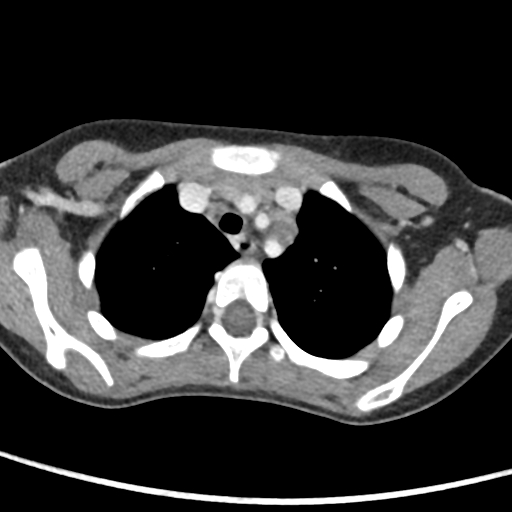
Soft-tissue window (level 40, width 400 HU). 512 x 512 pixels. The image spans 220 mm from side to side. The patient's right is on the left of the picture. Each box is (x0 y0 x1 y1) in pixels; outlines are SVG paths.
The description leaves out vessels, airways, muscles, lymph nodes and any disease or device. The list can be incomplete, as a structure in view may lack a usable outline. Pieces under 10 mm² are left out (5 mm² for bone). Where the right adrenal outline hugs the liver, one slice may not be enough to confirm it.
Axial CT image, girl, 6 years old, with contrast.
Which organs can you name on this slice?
Right lung, thymus, spinal canal, esophagus and left lung.
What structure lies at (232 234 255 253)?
Esophagus.
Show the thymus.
Outline M231 178H248L263 182L268 185L273 192L272 201L269 203L264 202L257 193L248 190L240 191L228 197L222 195L217 191L215 185L222 180Z.
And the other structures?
Right lung: outline M168 186L173 188L179 207L189 214L202 216L227 241L236 256L213 273L201 310L190 325L168 337H146L117 327L104 314L96 281V262L100 251L120 225L146 199Z
Spinal canal: outline M234 303H244L249 306L253 312V325L245 331H233L229 329L225 324L224 314L227 308Z
Left lung: outline M309 194L334 202L354 218L371 235L385 259L389 285L387 318L370 341L341 357L315 355L303 349L288 334L278 317L270 282L264 272L266 261L279 258L296 242L301 231L298 217Z
Bones: outline M29 248H35L40 255L46 275L47 305L53 318L67 334L85 344L101 358L112 379L111 385L106 382L96 367L83 354L73 348H66L63 351L64 367L57 368L49 362L46 355L45 334L35 313L29 287L13 268L16 255Z; (79 253 94 287); (88 311 115 339); outline M155 172H157L163 178V183L160 186L155 187L142 194L135 200L132 206L122 214V210L126 200Z; outline M194 327H197V331L186 348L181 351H177L173 354L160 357L140 355L137 352L143 346L173 338Z; outline M214 323L219 324L229 336L236 339L248 338L258 326L264 328L267 332L266 340L251 351L240 363L237 371V381H232L230 379V362L228 356L209 332V329Z; outline M228 147L263 149L269 153H275L277 157L274 160L275 164L273 168L266 172L254 174L228 170L217 166L214 163L212 157L215 149Z; outline M235 265H253L261 272L265 281L267 294V306L264 311H258L251 304L242 288L239 291L240 295L224 306L220 307L216 303L215 296L219 281L216 275L218 273H224L230 267Z; outline M274 321L294 344L312 356L327 360H360L366 362L367 366L355 375L346 378H336L317 369L296 363L290 358L285 350L282 357L277 360L271 352L274 348H283L272 329V323Z; (320 181 350 209); outline M460 291H465L471 296L472 300L470 304L453 316L446 324L433 347L403 385L400 394L387 403L366 410L360 409L357 403L363 396L369 391L386 384L399 376L425 349L436 331L445 302L450 296Z; (378 316 402 346); (388 246 404 289)
Skin surface: outline M112 118L319 134L377 135L407 140L439 152L477 182L510 195V345L434 405L407 417L370 425H349L280 405L223 397H172L122 408H101L56 393L1 353V159L27 150L74 126Z